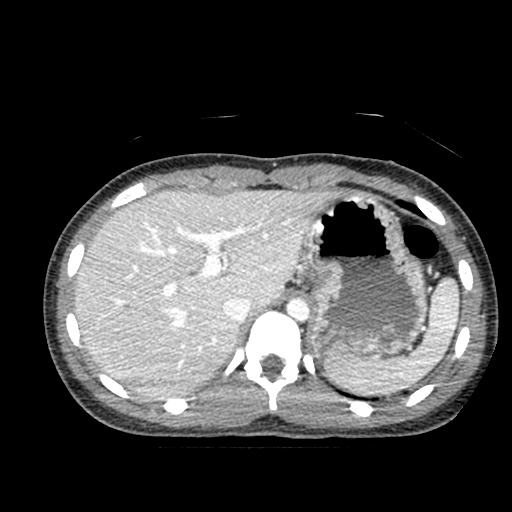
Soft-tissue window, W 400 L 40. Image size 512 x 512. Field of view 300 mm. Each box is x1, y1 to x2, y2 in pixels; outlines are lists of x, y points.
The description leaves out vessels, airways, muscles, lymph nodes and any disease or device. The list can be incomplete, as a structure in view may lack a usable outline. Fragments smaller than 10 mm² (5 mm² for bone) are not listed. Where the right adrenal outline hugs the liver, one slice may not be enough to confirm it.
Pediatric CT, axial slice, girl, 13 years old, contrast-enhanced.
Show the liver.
Outline [165, 191, 216, 197, 239, 192, 280, 191, 339, 191, 341, 194, 310, 215, 297, 262, 276, 300, 261, 307, 256, 307, 251, 297, 232, 297, 222, 303, 224, 315, 237, 323, 237, 334, 228, 357, 212, 379, 188, 395, 151, 399, 133, 392, 95, 362, 78, 325, 75, 286, 86, 251, 104, 223, 130, 204]; 120.3 cm².
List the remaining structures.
Spinal canal: x1=260 y1=354 x2=285 y2=373
Stomach: outline [350, 193, 371, 196, 397, 219, 403, 247, 419, 260, 423, 270, 425, 314, 413, 343, 403, 351, 358, 354, 348, 349, 336, 349, 319, 357, 313, 350, 317, 297, 307, 266, 306, 231, 317, 210]; 53.5 cm²
Spleen: outline [446, 276, 452, 277, 457, 284, 459, 313, 451, 341, 432, 369, 409, 387, 386, 394, 354, 393, 330, 380, 324, 360, 332, 352, 347, 352, 366, 360, 385, 360, 411, 353, 426, 334, 432, 294]; 19.8 cm²
Large intestine: x1=401 y1=222 x2=440 y2=259; 3.9 cm²
Bones: x1=66 y1=313 x2=80 y2=345; x1=67 y1=244 x2=84 y2=276; outline [101, 374, 110, 377, 118, 383, 126, 392, 128, 397, 122, 397, 108, 389, 100, 379]; outline [139, 183, 143, 184, 143, 188, 145, 190, 144, 195, 132, 199, 124, 204, 115, 207, 112, 206, 113, 201, 118, 195]; x1=163 y1=398 x2=187 y2=414; outline [268, 311, 283, 314, 296, 324, 299, 330, 301, 352, 297, 364, 297, 377, 284, 385, 277, 393, 274, 410, 270, 409, 269, 395, 266, 390, 248, 378, 244, 368, 248, 361, 245, 354, 232, 371, 228, 374, 225, 373, 236, 350, 240, 348, 245, 350, 256, 320] with a hole [269, 353, 275, 353, 285, 360, 285, 366, 281, 371, 282, 377, 273, 383, 259, 376, 261, 372, 259, 361]; x1=303 y1=355 x2=314 y2=373; x1=349 y1=401 x2=372 y2=416; x1=406 y1=384 x2=433 y2=406; outline [416, 196, 422, 198, 436, 207, 443, 216, 445, 222, 443, 224, 439, 224, 430, 219, 418, 206, 415, 199]; x1=455 y1=327 x2=469 y2=357; x1=458 y1=260 x2=472 y2=289
Skin surface: outline [192, 153, 245, 154, 264, 159, 289, 154, 337, 153, 392, 160, 430, 178, 452, 197, 473, 223, 491, 264, 497, 291, 498, 332, 477, 384, 448, 423, 434, 429, 392, 436, 156, 436, 109, 427, 90, 416, 74, 400, 52, 362, 44, 334, 44, 278, 54, 245, 73, 214, 110, 179, 149, 160]